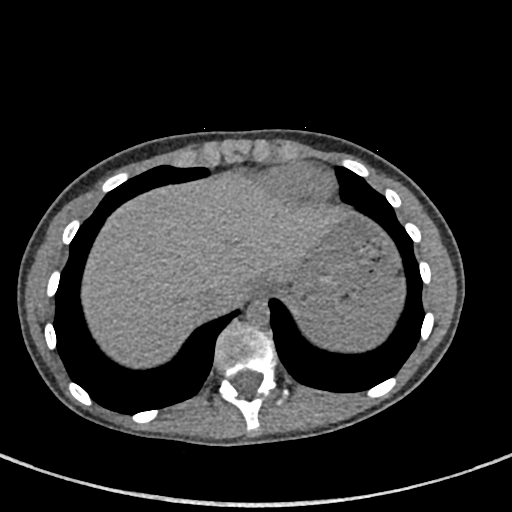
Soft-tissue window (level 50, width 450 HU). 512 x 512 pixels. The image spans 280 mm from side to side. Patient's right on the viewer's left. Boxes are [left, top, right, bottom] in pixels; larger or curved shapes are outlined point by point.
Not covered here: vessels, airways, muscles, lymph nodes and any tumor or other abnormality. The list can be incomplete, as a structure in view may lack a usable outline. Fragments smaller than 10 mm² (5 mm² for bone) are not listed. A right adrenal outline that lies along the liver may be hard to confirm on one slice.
Axial CT, 13-year-old female.
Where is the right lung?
Outline 159,166 203,168 207,174 142,191 120,203 105,218 91,242 79,280 79,305 85,327 97,349 109,361 126,370 144,372 169,364 197,328 223,316 232,313 233,316 215,338 209,372 194,395 164,407 123,413 101,405 72,380 56,346 56,293 70,257 70,244 104,197 131,178.
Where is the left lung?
Outline 340,167 362,178 388,202 411,239 421,279 423,320 415,346 393,375 359,391 330,391 295,379 280,360 270,323 269,303 278,300 299,334 310,345 333,354 347,355 365,354 379,348 398,325 408,295 402,256 396,242 376,220 342,199 336,172.
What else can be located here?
- Liver: outline 244,168 264,170 284,191 311,203 339,206 346,214 285,276 253,283 230,307 197,323 164,361 147,367 132,367 111,358 98,344 83,302 88,261 105,220 120,206 150,190
- Spinal canal: [234, 370, 262, 398]
- Esophagus: [248, 283, 271, 299]
- Heart: [270, 160, 337, 201]
- Stomach: outline 352,211 369,219 388,237 399,261 397,276 368,300 346,311 324,312 293,304 285,292 287,278 318,242
- Spleen: outline 401,280 405,282 405,291 395,323 381,342 368,349 337,351 317,345 300,330 292,312 292,309 296,308 328,316 346,314 369,303
- Skeleton: [45, 324, 55, 348]; [47, 272, 59, 295]; [62, 220, 79, 243]; [69, 383, 90, 404]; [102, 173, 126, 191]; [133, 410, 157, 423]; outline 224,380 226,380 236,391 237,394 234,397 237,400 244,400 246,402 251,402 256,399 261,400 261,403 257,411 257,420 259,425 256,428 248,429 246,419 242,411 234,403 228,401 223,397 220,388; outline 259,333 261,333 266,339 270,341 270,347 272,349 273,354 271,360 274,362 272,370 273,381 275,385 268,391 267,394 258,391 258,388 261,385 264,378 263,373 260,371 249,367 243,367 232,374 226,374 226,371 229,368 232,368 238,363 244,364 249,359 251,359 259,353 258,351 262,349 264,346 259,336; [343, 160, 367, 176]; [368, 378, 395, 397]; [386, 189, 400, 207]; [405, 223, 420, 241]; [420, 262, 430, 283]; [421, 313, 433, 339]
- Outer skin contour: outline 261,129 317,132 357,144 393,164 428,196 451,230 464,275 463,304 445,353 431,372 397,402 362,421 312,437 251,445 195,445 130,435 79,415 66,406 41,377 26,348 20,326 18,274 26,246 42,216 79,175 131,146 178,134